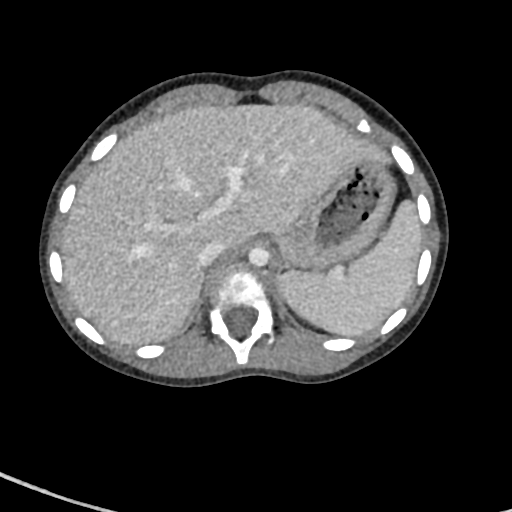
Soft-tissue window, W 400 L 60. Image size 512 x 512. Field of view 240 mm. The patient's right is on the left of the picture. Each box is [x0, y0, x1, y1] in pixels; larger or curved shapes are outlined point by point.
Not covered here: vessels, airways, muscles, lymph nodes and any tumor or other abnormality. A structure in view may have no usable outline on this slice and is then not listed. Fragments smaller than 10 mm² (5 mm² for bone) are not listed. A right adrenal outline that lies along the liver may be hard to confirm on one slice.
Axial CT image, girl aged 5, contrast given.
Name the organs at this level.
Spinal canal, liver, spleen, stomach and pancreas.
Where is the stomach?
Outline 365,163 386,167 393,178 395,196 387,218 375,240 362,253 329,267 319,267 310,258 306,243 308,219 314,201 334,178 349,168; 14.5 cm².
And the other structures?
- Spinal canal: [223, 307, 257, 337]
- Liver: outline 282,103 302,104 335,116 383,147 391,160 388,163 359,162 346,167 321,188 292,223 242,239 217,254 203,271 187,321 170,338 142,347 127,347 102,335 76,310 62,277 64,228 76,194 88,174 129,134 170,114 200,106; 97.1 cm²
- Spleen: outline 407,199 414,201 417,212 417,266 405,296 384,321 361,335 345,336 310,323 288,305 279,289 281,275 288,271 330,275 345,273 355,261 377,247 400,204; 20.4 cm²
- Pancreas: [273, 227, 311, 267]; 2.2 cm²
- Bones: [50, 253, 61, 280]; [60, 186, 75, 211]; [76, 319, 102, 342]; [92, 135, 115, 159]; [138, 346, 162, 357]; outline 240,273 248,274 260,286 271,314 271,329 267,333 262,334 252,344 247,359 243,363 237,360 234,351 227,342 213,331 211,319 212,312 218,310 228,335 237,342 243,342 251,335 258,318 258,311 249,303 235,301 230,295 222,296 222,292 228,287 231,278; [325, 339, 352, 350]; [359, 121, 368, 131]; [382, 309, 405, 332]; [392, 147, 413, 173]; [418, 196, 429, 222]; [418, 251, 430, 282]
- Skin surface: outline 285,70 323,74 366,94 406,129 431,166 445,203 448,242 441,277 423,317 413,331 383,357 353,373 319,383 252,376 181,387 137,379 96,361 61,326 49,304 40,274 42,221 60,173 107,116 155,84 201,72 256,75